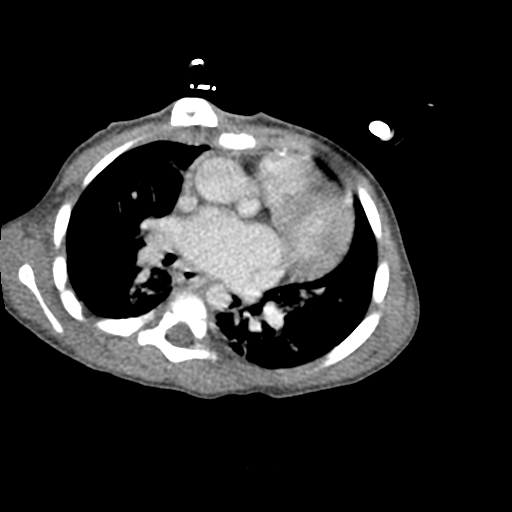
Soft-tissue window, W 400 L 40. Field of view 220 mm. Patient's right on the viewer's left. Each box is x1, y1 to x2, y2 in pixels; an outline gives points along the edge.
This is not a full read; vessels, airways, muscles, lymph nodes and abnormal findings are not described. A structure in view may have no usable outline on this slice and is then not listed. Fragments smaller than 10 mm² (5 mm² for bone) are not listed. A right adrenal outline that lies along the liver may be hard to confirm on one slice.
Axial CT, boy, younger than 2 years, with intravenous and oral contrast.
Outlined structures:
[{"structure": "right lung", "location": ["outline [157, 141, 203, 147, 182, 174, 180, 191, 171, 211, 160, 217, 145, 217, 138, 225, 143, 244, 136, 254, 139, 269, 133, 282, 142, 284, 155, 277, 157, 270, 162, 270, 170, 279, 169, 292, 156, 306, 139, 315, 117, 318, 97, 315, 78, 297, 68, 275, 66, 234, 72, 210, 83, 191, 109, 164, 134, 148]"]},
{"structure": "heart", "location": ["outline [211, 152, 294, 153, 310, 159, 321, 176, 344, 192, 351, 202, 351, 235, 340, 260, 315, 279, 260, 290, 221, 281, 174, 249, 163, 219, 176, 208, 192, 163]"]},
{"structure": "spinal canal", "location": ["x1=169 y1=324 x2=191 y2=346"]},
{"structure": "esophagus", "location": ["x1=175 y1=268 x2=203 y2=285"]},
{"structure": "left lung", "location": ["outline [355, 203, 362, 208, 376, 245, 371, 297, 358, 324, 327, 352, 291, 367, 263, 367, 235, 351, 231, 345, 233, 341, 218, 324, 218, 315, 231, 314, 236, 325, 244, 323, 253, 333, 260, 332, 264, 325, 281, 329, 289, 308, 273, 300, 264, 301, 264, 294, 289, 284, 312, 282, 333, 270, 343, 260, 352, 242]"]},
{"structure": "skeleton", "location": ["outline [25, 264, 27, 264, 31, 268, 35, 286, 37, 288, 39, 295, 45, 306, 61, 327, 61, 331, 55, 329, 36, 295, 27, 285, 20, 280, 18, 273, 20, 268]", "outline [58, 257, 63, 258, 65, 262, 66, 277, 63, 289, 65, 291, 71, 292, 80, 305, 81, 319, 74, 317, 66, 309, 61, 298, 62, 292, 55, 284, 53, 276, 53, 265]", "x1=54 y1=205 x2=69 y2=245", "outline [128, 142, 132, 143, 118, 154, 87, 183, 84, 183, 86, 176, 100, 160, 110, 152]", "outline [150, 313, 150, 315, 143, 321, 142, 324, 129, 335, 110, 333, 103, 330, 98, 325, 99, 322, 106, 320, 141, 318]", "outline [189, 295, 196, 297, 203, 304, 205, 309, 205, 333, 198, 338, 185, 321, 179, 320, 165, 331, 163, 337, 167, 342, 176, 347, 204, 350, 209, 353, 207, 357, 191, 358, 175, 362, 170, 360, 154, 344, 147, 343, 142, 345, 138, 342, 140, 332, 158, 326, 166, 312, 173, 312, 172, 304, 180, 296]", "x1=221 y1=134 x2=253 y2=148", "outline [373, 314, 378, 315, 378, 320, 375, 327, 365, 340, 346, 356, 333, 363, 326, 365, 325, 363, 332, 351, 347, 338, 367, 317]", "x1=359 y1=188 x2=381 y2=237", "x1=373 y1=263 x2=388 y2=302"]},
{"structure": "outer skin contour", "location": ["outline [179, 99, 203, 100, 217, 110, 240, 116, 264, 114, 304, 128, 327, 139, 371, 174, 395, 217, 419, 304, 417, 324, 411, 338, 386, 365, 357, 381, 298, 395, 274, 397, 253, 391, 199, 397, 177, 389, 145, 385, 86, 365, 46, 342, 8, 310, 0, 270, 3, 228, 40, 202, 71, 154, 96, 133, 114, 122, 158, 112, 166, 104]"]}]